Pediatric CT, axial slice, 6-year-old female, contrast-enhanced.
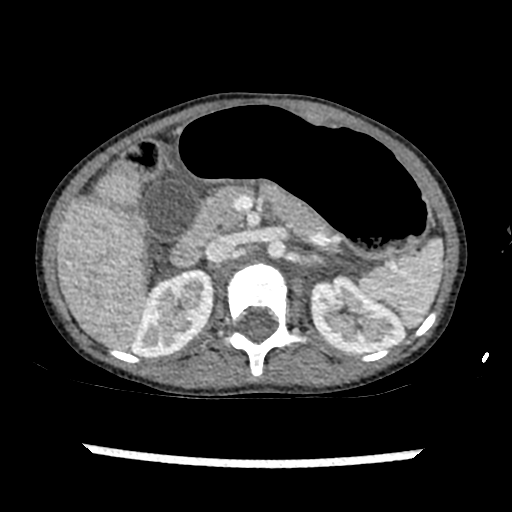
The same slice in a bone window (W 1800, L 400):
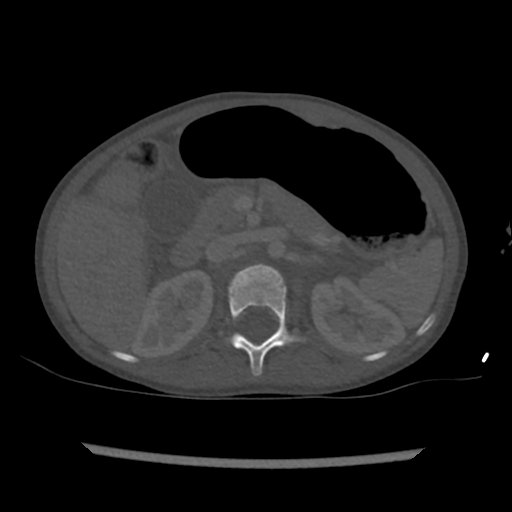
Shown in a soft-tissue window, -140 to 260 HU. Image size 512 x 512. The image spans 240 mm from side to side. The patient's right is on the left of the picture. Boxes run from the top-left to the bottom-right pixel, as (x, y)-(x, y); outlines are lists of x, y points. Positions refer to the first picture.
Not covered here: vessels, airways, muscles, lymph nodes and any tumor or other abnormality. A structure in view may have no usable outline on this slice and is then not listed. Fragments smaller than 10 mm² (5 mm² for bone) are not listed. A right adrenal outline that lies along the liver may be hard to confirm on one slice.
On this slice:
Liver: outline (109, 171) (129, 176) (140, 189) (137, 218) (145, 255) (146, 292) (129, 348) (124, 351) (103, 345) (79, 325) (60, 289) (56, 263) (58, 234) (68, 204) (73, 198) (89, 194); 27.1 cm²
Large intestine: (111, 137)-(171, 183); 4.1 cm²
Right kidney: outline (193, 269) (203, 270) (212, 282) (212, 307) (203, 328) (185, 346) (169, 355) (147, 358) (135, 354) (131, 347) (152, 288) (167, 278); 11.1 cm²
Gallbladder: outline (168, 179) (184, 181) (192, 189) (198, 200) (198, 213) (193, 225) (184, 235) (173, 241) (163, 240) (152, 235) (147, 230) (142, 217) (142, 203) (146, 191) (152, 185); 6.2 cm²
Duodenum: outline (197, 220) (199, 220) (206, 229) (213, 232) (215, 235) (206, 243) (201, 256) (194, 265) (188, 268) (176, 267) (170, 261) (170, 252) (172, 248) (194, 227); 2.6 cm²
Stomach: outline (247, 102) (278, 104) (312, 120) (359, 128) (382, 140) (407, 166) (427, 196) (432, 222) (424, 240) (398, 255) (362, 257) (310, 209) (267, 181) (204, 183) (189, 176) (176, 157) (174, 144) (179, 128) (204, 112); 49.3 cm²
Pancreas: outline (261, 182) (273, 186) (294, 199) (321, 220) (332, 231) (332, 235) (314, 234) (308, 240) (300, 239) (284, 225) (265, 199) (251, 194) (241, 195) (233, 202) (234, 209) (244, 213) (242, 220) (234, 229) (216, 232) (201, 221) (200, 212) (204, 202) (214, 190) (225, 186) (252, 187); 7.7 cm²
Spinal canal: (239, 307)-(275, 340)
Left kidney: outline (338, 275) (347, 278) (370, 300) (398, 316) (405, 331) (402, 341) (385, 349) (356, 354) (334, 348) (323, 337) (312, 318) (312, 290) (318, 283) (330, 281); 11.0 cm²
Spleen: outline (434, 237) (442, 241) (440, 282) (427, 315) (419, 325) (411, 329) (404, 323) (400, 313) (392, 304) (367, 294) (358, 283) (375, 267) (390, 267) (401, 256) (419, 252); 9.1 cm²
Bones: (114, 351)-(135, 361); outline (255, 264) (270, 266) (281, 275) (285, 286) (285, 327) (291, 335) (298, 338) (285, 345) (271, 348) (265, 354) (261, 371) (257, 375) (252, 372) (248, 354) (243, 349) (235, 347) (230, 342) (230, 338) (237, 333) (254, 344) (259, 344) (278, 328) (278, 318) (264, 305) (248, 306) (234, 317) (230, 312) (228, 299) (228, 287) (235, 274); (365, 350)-(385, 361); (418, 315)-(434, 334)
Skin surface: outline (222, 93) (297, 95) (333, 102) (405, 139) (440, 174) (461, 217) (466, 242) (465, 272) (449, 321) (436, 341) (416, 360) (372, 383) (323, 395) (304, 397) (258, 393) (200, 399) (169, 395) (116, 376) (81, 356) (58, 331) (42, 300) (36, 275) (38, 228) (58, 184) (86, 155) (126, 128) (167, 108)